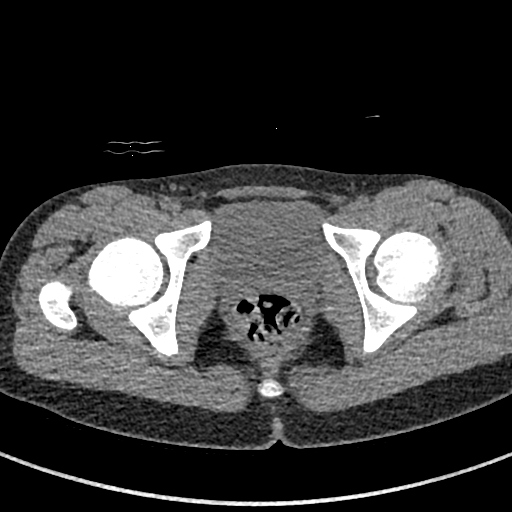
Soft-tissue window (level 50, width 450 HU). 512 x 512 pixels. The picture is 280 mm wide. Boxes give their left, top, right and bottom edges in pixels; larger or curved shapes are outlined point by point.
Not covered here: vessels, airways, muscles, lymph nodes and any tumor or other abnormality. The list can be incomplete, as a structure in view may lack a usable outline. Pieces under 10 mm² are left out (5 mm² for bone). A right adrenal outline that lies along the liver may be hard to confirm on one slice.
Axial CT, girl aged 13.
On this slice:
Right proximal femur: left=39, top=281, right=76, bottom=329; outline (121, 237) (134, 237) (148, 243) (156, 252) (163, 272) (161, 285) (156, 294) (143, 305) (131, 308) (107, 301) (94, 292) (90, 285) (91, 265) (95, 256) (110, 242); 16.1 cm²
Urinary bladder: outline (238, 200) (317, 203) (322, 211) (324, 261) (321, 269) (308, 273) (221, 274) (216, 271) (210, 257) (214, 213) (222, 204); 23.8 cm²
Rectum: outline (261, 286) (278, 286) (292, 290) (309, 304) (313, 312) (311, 327) (300, 346) (285, 360) (267, 365) (254, 358) (236, 341) (226, 321) (228, 301) (239, 292); 15.6 cm²
Left proximal femur: outline (403, 231) (417, 232) (428, 237) (439, 251) (443, 262) (437, 287) (429, 296) (419, 301) (395, 298) (384, 291) (376, 281) (374, 258) (378, 248) (387, 238); 11.6 cm²
Other bones: outline (204, 221) (210, 223) (209, 239) (204, 247) (193, 251) (188, 256) (183, 271) (175, 313) (177, 352) (166, 355) (152, 345) (132, 324) (128, 316) (133, 310) (157, 301) (168, 287) (170, 267) (167, 258) (155, 244) (155, 238) (159, 234) (195, 226); left=261, top=382, right=279, bottom=395; outline (325, 223) (339, 228) (368, 229) (377, 232) (380, 237) (364, 264) (368, 288) (392, 303) (416, 308) (416, 312) (409, 319) (371, 352) (363, 348) (365, 324) (358, 292) (345, 259) (326, 239) (323, 228)
Skin surface: outline (237, 164) (285, 164) (350, 174) (432, 176) (483, 192) (510, 208) (510, 397) (435, 425) (380, 439) (329, 447) (276, 446) (239, 451) (185, 447) (126, 437) (70, 421) (1, 395) (1, 248) (36, 207) (62, 192) (89, 184) (183, 174)